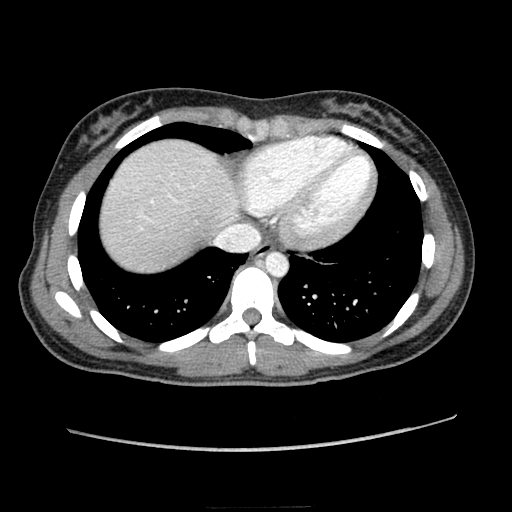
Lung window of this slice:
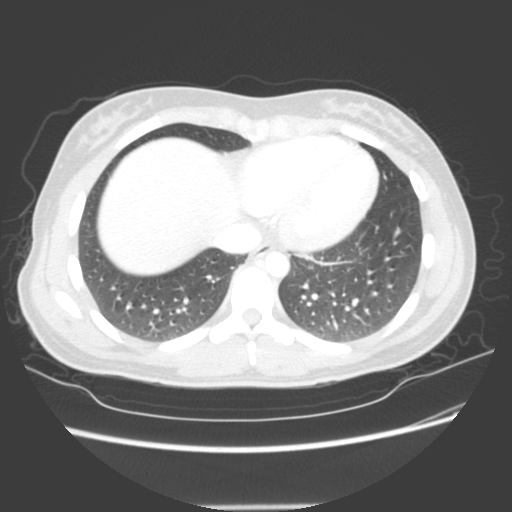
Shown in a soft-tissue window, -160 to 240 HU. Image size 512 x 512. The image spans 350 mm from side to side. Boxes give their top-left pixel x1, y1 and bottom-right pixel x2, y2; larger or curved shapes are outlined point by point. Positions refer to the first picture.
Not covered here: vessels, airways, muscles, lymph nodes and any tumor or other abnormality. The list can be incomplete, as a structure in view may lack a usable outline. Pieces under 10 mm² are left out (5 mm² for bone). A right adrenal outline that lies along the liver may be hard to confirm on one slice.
CT, axial slice, 15 y, female, IV contrast given.
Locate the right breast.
Outline [151, 94, 160, 95, 163, 96, 163, 98, 155, 105, 126, 121, 107, 139, 89, 152, 77, 155, 72, 154, 72, 148, 78, 137, 99, 112, 113, 108, 125, 100, 141, 100].
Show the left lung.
Outline [364, 145, 380, 150, 409, 179, 419, 202, 421, 258, 409, 294, 384, 325, 361, 337, 335, 341, 295, 323, 284, 310, 278, 287, 290, 271, 292, 255, 320, 266, 344, 263, 324, 261, 322, 256, 317, 258, 315, 254, 350, 235, 376, 197, 380, 174].
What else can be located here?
Right lung: outline [177, 122, 228, 130, 249, 144, 233, 151, 215, 151, 185, 137, 160, 137, 132, 149, 119, 160, 103, 188, 95, 225, 99, 245, 112, 264, 136, 276, 163, 274, 207, 248, 218, 248, 226, 254, 239, 254, 245, 258, 235, 268, 231, 267, 225, 295, 206, 321, 186, 333, 152, 341, 123, 331, 102, 314, 82, 274, 78, 258, 78, 230, 86, 199, 112, 159, 141, 136] with a hole [183, 306, 186, 310, 177, 314, 175, 309]
Liver: outline [164, 140, 189, 142, 207, 150, 217, 159, 236, 188, 239, 218, 221, 228, 205, 246, 177, 264, 153, 272, 134, 272, 115, 262, 104, 247, 99, 227, 102, 202, 114, 173, 124, 160, 138, 149]
Heart: outline [318, 135, 340, 138, 361, 149, 374, 165, 375, 188, 361, 216, 341, 237, 313, 249, 293, 249, 277, 242, 245, 214, 239, 193, 240, 169, 245, 158, 257, 148, 291, 138]
Spinal canal: outline [248, 308, 255, 308, 259, 312, 260, 318, 257, 323, 249, 324, 244, 321, 243, 312]
Esophagus: x1=250 y1=243 x2=272 y2=258
Left breast: outline [324, 98, 362, 100, 376, 108, 391, 111, 420, 139, 425, 147, 424, 150, 419, 153, 414, 153, 385, 131, 350, 115, 341, 113, 321, 115, 318, 111, 318, 107]
Skeleton: outline [57, 292, 63, 292, 69, 296, 79, 310, 79, 317, 72, 315, 57, 302, 55, 298]; outline [70, 256, 74, 256, 77, 259, 81, 271, 82, 283, 78, 289, 74, 287, 67, 270, 67, 262]; outline [81, 192, 84, 194, 85, 200, 79, 222, 75, 231, 71, 235, 68, 230, 69, 214, 73, 203]; outline [92, 310, 99, 313, 116, 330, 121, 341, 117, 341, 111, 338, 96, 325, 90, 313]; outline [156, 116, 158, 117, 160, 125, 146, 131, 123, 146, 116, 147, 116, 144, 120, 139, 130, 130]; outline [206, 328, 208, 329, 207, 333, 200, 340, 190, 346, 173, 352, 168, 352, 160, 349, 160, 346, 165, 342, 174, 340, 198, 329]; outline [249, 267, 258, 268, 269, 278, 273, 290, 271, 314, 277, 322, 290, 330, 302, 331, 327, 342, 343, 344, 350, 350, 343, 354, 326, 354, 312, 349, 295, 336, 289, 345, 276, 341, 269, 334, 254, 330, 262, 318, 261, 313, 255, 307, 248, 307, 242, 313, 242, 319, 249, 327, 247, 331, 233, 333, 227, 339, 217, 343, 211, 341, 210, 330, 232, 312, 231, 296, 236, 276]; x1=247 y1=341 x2=256 y2=364; outline [344, 125, 352, 126, 367, 132, 375, 137, 382, 145, 380, 147, 377, 147, 348, 135, 342, 131]; outline [413, 294, 417, 294, 418, 299, 412, 312, 394, 330, 384, 335, 393, 324, 394, 319, 400, 309]; outline [411, 171, 416, 173, 423, 182, 427, 195, 426, 198, 423, 200, 420, 199, 414, 189, 410, 179]; outline [427, 234, 430, 234, 433, 237, 435, 244, 434, 258, 432, 264, 429, 267, 422, 260, 422, 244, 424, 237]
Outer skin contour: outline [153, 88, 198, 88, 248, 98, 274, 99, 317, 90, 343, 90, 381, 100, 405, 115, 425, 133, 443, 158, 471, 226, 473, 278, 465, 305, 451, 328, 429, 349, 398, 365, 342, 379, 286, 387, 173, 385, 87, 371, 54, 356, 30, 326, 19, 294, 20, 275, 32, 247, 38, 200, 64, 141, 84, 116, 108, 100]